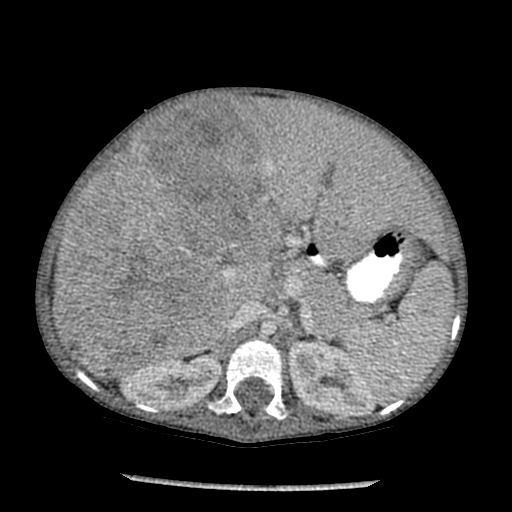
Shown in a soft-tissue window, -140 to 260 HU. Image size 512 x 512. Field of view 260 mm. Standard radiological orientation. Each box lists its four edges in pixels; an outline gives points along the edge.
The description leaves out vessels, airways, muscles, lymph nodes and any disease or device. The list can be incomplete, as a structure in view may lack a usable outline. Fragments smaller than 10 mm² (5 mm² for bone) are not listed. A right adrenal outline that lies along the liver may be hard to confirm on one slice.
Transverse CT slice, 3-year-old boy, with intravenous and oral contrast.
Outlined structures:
| Structure | Location |
|---|---|
| Liver | outline (213, 95) (257, 95) (307, 102) (348, 116) (376, 131) (413, 164) (425, 182) (445, 225) (451, 263) (444, 262) (415, 232) (402, 226) (385, 225) (355, 257) (301, 274) (283, 296) (248, 303) (205, 351) (194, 356) (173, 355) (117, 376) (92, 373) (67, 352) (53, 321) (53, 276) (66, 217) (88, 181) (137, 128) (178, 102) |
| Right kidney | outline (200, 356) (215, 358) (221, 364) (221, 372) (213, 387) (191, 405) (171, 410) (148, 408) (132, 403) (121, 391) (122, 380) (134, 371) (171, 358) (188, 362) |
| Spinal canal | outline (249, 377) (260, 378) (267, 382) (273, 389) (273, 396) (270, 402) (265, 407) (255, 410) (246, 409) (236, 399) (234, 394) (234, 389) (236, 385) (240, 381) |
| Left kidney | outline (308, 340) (322, 342) (347, 355) (359, 379) (375, 401) (375, 406) (369, 413) (360, 416) (325, 413) (309, 407) (298, 397) (290, 374) (288, 351) (294, 343) |
| Pancreas | outline (316, 272) (330, 272) (333, 274) (351, 305) (352, 312) (345, 336) (339, 342) (321, 340) (310, 331) (310, 306) (302, 291) (302, 284) (308, 274) |
| Duodenum | left=305, top=242, right=325, bottom=268 |
| Spleen | outline (430, 260) (444, 263) (453, 281) (454, 303) (447, 342) (435, 365) (413, 389) (382, 404) (350, 354) (346, 337) (358, 321) (393, 311) (418, 271) |
| Stomach | outline (388, 229) (398, 229) (419, 239) (423, 246) (423, 258) (409, 283) (398, 295) (378, 305) (362, 305) (353, 300) (346, 290) (346, 271) (353, 261) (365, 253) (375, 237) |
| Bones | left=78, top=372, right=96, bottom=389; left=141, top=406, right=150, bottom=409; outline (256, 340) (270, 344) (279, 355) (280, 398) (281, 403) (289, 413) (279, 419) (266, 411) (275, 394) (272, 385) (258, 375) (246, 376) (234, 386) (233, 395) (240, 405) (239, 410) (229, 413) (225, 411) (219, 414) (216, 413) (209, 405) (225, 398) (228, 387) (226, 373) (232, 355) (243, 344); left=381, top=400, right=402, bottom=414; left=452, top=317, right=459, bottom=338 |
| Skin surface | outline (231, 86) (304, 92) (333, 100) (368, 116) (399, 137) (421, 158) (449, 202) (461, 236) (467, 268) (467, 312) (463, 333) (453, 358) (435, 385) (412, 407) (389, 421) (353, 431) (259, 443) (179, 431) (135, 420) (99, 405) (61, 373) (44, 346) (36, 319) (37, 268) (50, 225) (78, 176) (114, 136) (150, 107) (184, 92) |